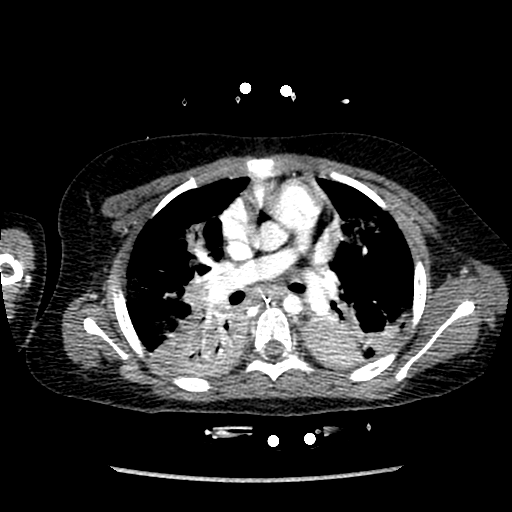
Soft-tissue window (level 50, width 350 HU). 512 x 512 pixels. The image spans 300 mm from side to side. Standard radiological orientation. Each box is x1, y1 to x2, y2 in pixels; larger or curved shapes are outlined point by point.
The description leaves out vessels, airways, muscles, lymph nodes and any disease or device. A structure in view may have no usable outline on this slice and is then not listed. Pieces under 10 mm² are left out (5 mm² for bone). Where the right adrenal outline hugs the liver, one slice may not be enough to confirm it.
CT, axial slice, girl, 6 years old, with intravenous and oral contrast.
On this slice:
Right lung: outline [240, 177, 248, 179, 247, 185, 219, 215, 220, 254, 214, 255, 207, 247, 199, 224, 186, 231, 187, 249, 193, 260, 208, 269, 204, 273, 196, 273, 184, 287, 181, 298, 189, 307, 189, 313, 177, 320, 160, 344, 149, 350, 134, 328, 126, 303, 126, 270, 138, 234, 151, 218, 180, 194, 220, 179]
Heart: outline [288, 173, 309, 178, 324, 191, 339, 217, 339, 240, 332, 255, 316, 269, 287, 279, 263, 279, 242, 271, 231, 261, 224, 247, 222, 219, 232, 202, 251, 184, 267, 176]
Esophagus: x1=260 y1=291 x2=278 y2=307
Spinal canal: x1=264 y1=340 x2=283 y2=358
Left lung: outline [320, 179, 350, 186, 385, 210, 401, 230, 411, 253, 414, 268, 411, 306, 378, 331, 364, 331, 355, 310, 340, 297, 340, 281, 330, 263, 344, 238, 342, 221, 320, 186]
Skeleton: x1=0 y1=253 x2=22 y2=285; outline [86, 318, 90, 318, 93, 320, 95, 324, 108, 338, 127, 356, 123, 358, 100, 335, 89, 333, 84, 328, 84, 320]; outline [114, 294, 121, 295, 124, 300, 129, 320, 139, 341, 139, 345, 141, 347, 140, 353, 138, 353, 130, 345, 121, 330, 114, 307]; outline [191, 178, 195, 182, 194, 187, 186, 189, 177, 194, 155, 212, 160, 202, 168, 194]; x1=176 y1=377 x2=207 y2=391; x1=248 y1=159 x2=273 y2=171; outline [290, 356, 296, 356, 302, 360, 310, 367, 310, 370, 307, 372, 299, 367, 291, 367, 283, 371, 275, 379, 272, 379, 268, 374, 258, 369, 248, 369, 248, 366, 255, 361, 267, 364, 276, 364, 287, 360]; x1=255 y1=309 x2=291 y2=351; outline [333, 172, 346, 176, 363, 184, 372, 190, 384, 202, 384, 204, 379, 205, 359, 189, 335, 179, 331, 175]; outline [389, 355, 391, 355, 392, 357, 390, 364, 377, 375, 367, 380, 357, 381, 352, 378, 352, 375, 361, 367]; outline [465, 301, 469, 301, 473, 304, 473, 311, 467, 315, 458, 317, 447, 325, 430, 346, 410, 364, 405, 375, 402, 378, 397, 379, 396, 375, 399, 371, 425, 346, 439, 328, 453, 314, 459, 305]; x1=414 y1=265 x2=426 y2=322
Outer skin contour: outline [326, 132, 369, 134, 414, 151, 434, 166, 474, 211, 510, 244, 510, 299, 489, 359, 476, 378, 444, 395, 396, 407, 274, 417, 131, 411, 60, 395, 33, 376, 18, 349, 1, 300, 0, 232, 3, 217, 24, 214, 37, 221, 44, 230, 46, 279, 36, 313, 39, 318, 52, 297, 61, 270, 63, 251, 57, 224, 60, 202, 73, 178, 102, 152, 133, 140, 184, 133, 291, 136]